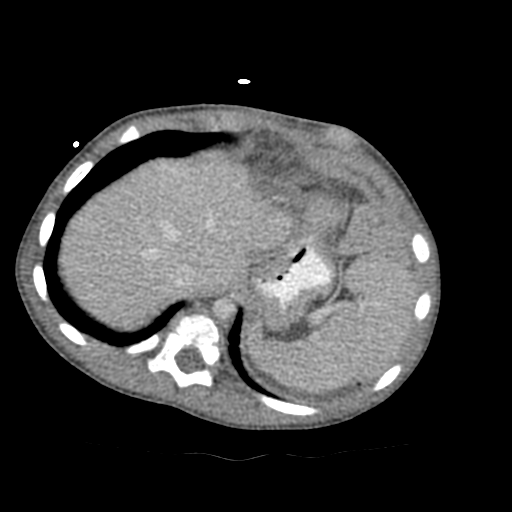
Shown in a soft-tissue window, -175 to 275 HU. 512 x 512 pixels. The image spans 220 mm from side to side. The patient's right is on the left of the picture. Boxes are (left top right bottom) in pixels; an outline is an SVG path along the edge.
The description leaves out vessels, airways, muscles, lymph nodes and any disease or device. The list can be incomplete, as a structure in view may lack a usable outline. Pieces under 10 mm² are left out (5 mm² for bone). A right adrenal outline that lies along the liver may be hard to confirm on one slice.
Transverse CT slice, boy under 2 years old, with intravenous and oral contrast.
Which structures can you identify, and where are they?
Spinal canal: outline M185 346L194 347L199 351L202 365L196 371L189 373L184 372L175 360L176 355Z
Right lung: outline M162 130L213 133L218 139L184 156H157L140 163L88 198L69 218L60 238L56 259L59 280L73 302L96 322L115 332H136L147 327L170 306L181 304L166 323L149 336L127 344H112L81 331L59 313L48 292L44 256L62 202L92 168L112 150Z; about 12.9 cm² on this slice
Left lung: outline M239 314L241 315V324L239 331L238 348L242 366L250 381L243 377L237 370L232 362L229 352L228 336Z; about 1.1 cm² on this slice
Liver: outline M212 150L224 151L232 159L246 164L251 196L256 202H266L288 214L287 240L250 254L249 279L243 287L182 293L166 301L144 323L132 329H120L104 322L74 297L60 271V253L69 223L94 197L141 166L160 159H187Z; about 48.9 cm² on this slice
Spleen: outline M366 253L397 262L415 274L409 326L395 358L370 375L323 392L294 387L259 370L248 354L251 342L260 339L294 342L322 329L335 313L358 309L343 278L351 263Z; about 22.0 cm² on this slice
Stomach: outline M312 189L340 192L348 200L347 221L327 243L336 282L326 298L309 305L294 327L283 333H272L266 328L261 302L251 280L276 264L285 253L298 229L304 198Z; about 13.6 cm² on this slice
Small intestine: outline M358 204L373 206L394 221L407 244L413 262L412 266L372 252H362L356 255L336 253V244L345 231L352 212Z; about 5.3 cm² on this slice
Large intestine: (350 378 369 388)
Skeleton: (33 266 45 299); (39 213 54 245); (60 323 85 345); (64 162 92 191); (120 126 138 142); (128 335 158 353); outline M194 316H203L212 321L218 334L217 341L212 344L217 347L219 354L212 364H208L199 348L195 345L196 341L194 339L192 343L185 344L173 357L177 367L185 374L206 370L211 378V383L210 385L192 383L180 386L168 371L160 369L153 372L150 370L148 363L161 352L169 334L176 331L181 320L185 317L190 318Z; (262 396 315 415); (374 365 400 389); (412 234 429 261); (415 293 430 319)
Outer skin contour: outline M196 104L245 106L346 128L370 144L390 164L409 191L435 243L439 303L423 354L402 383L382 401L348 419L318 427H237L169 403L135 397L101 383L64 358L34 324L18 288L16 260L26 229L50 185L91 140L120 119L145 110Z